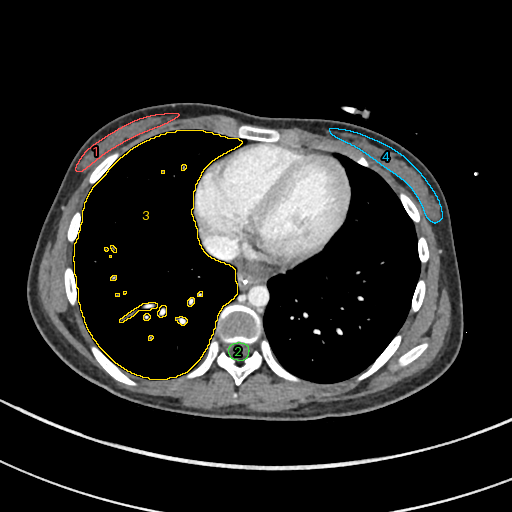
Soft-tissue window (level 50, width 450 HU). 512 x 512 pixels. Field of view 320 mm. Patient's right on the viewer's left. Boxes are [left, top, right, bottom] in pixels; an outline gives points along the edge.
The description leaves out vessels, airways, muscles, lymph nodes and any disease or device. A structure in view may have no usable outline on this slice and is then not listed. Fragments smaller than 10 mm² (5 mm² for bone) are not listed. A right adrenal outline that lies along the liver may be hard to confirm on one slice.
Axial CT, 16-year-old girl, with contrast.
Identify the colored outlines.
1: right breast
2: spinal canal
3: right lung
4: left breast
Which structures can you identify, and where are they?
- Spinal canal: outline 237,342 244,343 248,346 248,355 243,360 233,359 230,357 228,353 229,346
- Right lung: outline 176,130 203,130 242,141 203,170 195,185 191,210 203,250 235,269 237,294 222,307 207,348 187,372 167,379 149,379 115,363 88,331 78,302 74,243 82,221 84,202 108,169 138,144 with a hole 149,302 157,306 138,310 119,321 with a hole 162,305 166,307 166,314 160,317 157,312 with a hole 180,316 187,320 183,325 175,319; 111.3 cm²
- Left lung: outline 340,156 379,175 400,201 413,223 419,275 405,319 384,349 358,373 340,381 320,383 295,375 279,361 264,330 264,314 270,301 268,281 321,253 346,221 352,187; 80.0 cm²
- Heart: outline 256,143 279,144 327,154 345,172 350,195 341,225 318,251 292,265 261,267 227,261 209,253 202,244 194,213 198,183 211,165; 60.7 cm²
- Esophagus: outline 244,270 256,273 259,279 259,283 257,285 251,286 246,291 241,291 238,285 237,272; 1.5 cm²
- Right breast: outline 164,113 178,113 179,115 167,123 140,133 117,145 82,171 75,170 76,164 84,152 108,134 139,118; 6.1 cm²
- Left breast: outline 329,128 345,129 360,133 391,147 403,155 421,173 434,191 441,206 442,218 435,223 430,221 426,217 416,195 402,179 358,148 332,135; 9.8 cm²
- Bones: outline 67,269 71,270 75,283 76,295 75,301 72,304 68,299 65,291 64,274; [67, 213, 80, 240]; outline 114,154 116,154 117,156 106,170 94,182 90,182 89,179 93,171 105,159; outline 92,348 97,349 125,376 131,380 134,383 134,385 121,382 108,373 96,359 92,351; outline 213,342 217,343 217,352 211,361 209,367 201,375 189,377 189,374 197,369 204,362 208,356 210,346; outline 256,351 261,356 261,361 259,365 245,376 238,385 236,384 231,374 217,361 218,356 223,352 226,356 233,360 233,364 235,366 240,368 245,365 245,360; outline 232,305 242,305 251,309 259,319 259,327 257,326 254,317 245,311 232,311 222,318 221,315 223,311 227,307; [225, 336, 257, 343]; outline 243,126 264,130 272,130 276,132 279,137 275,141 268,142 257,139 250,139 247,137 240,137 238,135 238,131; outline 263,341 265,341 269,346 271,355 276,363 286,372 293,376 296,379 295,380 286,379 278,375 271,368 262,351; [358, 158, 367, 165]; outline 397,336 400,337 400,342 391,356 374,372 362,379 359,379 360,376 373,365 393,339; outline 422,344 427,344 427,346 416,358 405,365 402,365 400,363 399,360 404,354; outline 402,194 406,196 416,207 419,213 418,221 415,221 409,215 404,207 401,200; outline 420,281 422,281 425,285 425,292 421,305 415,311 412,307 412,299 416,287; [418, 238, 429, 262]
- Skin surface: outline 174,102 214,104 274,119 320,118 357,122 410,152 441,189 451,221 463,304 463,335 451,364 422,389 358,415 313,421 263,421 255,418 214,421 134,405 91,383 65,363 38,330 26,295 30,263 48,211 74,157 103,126 129,112